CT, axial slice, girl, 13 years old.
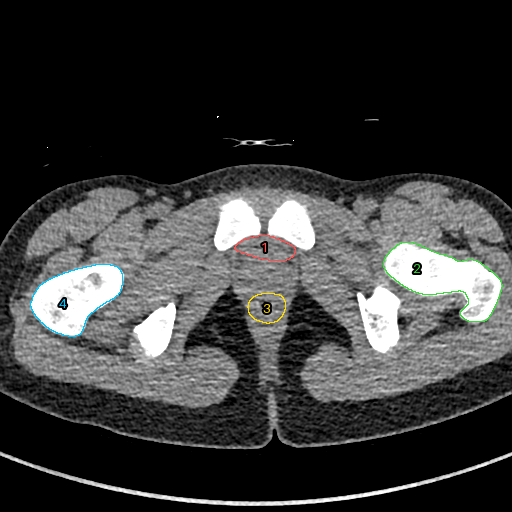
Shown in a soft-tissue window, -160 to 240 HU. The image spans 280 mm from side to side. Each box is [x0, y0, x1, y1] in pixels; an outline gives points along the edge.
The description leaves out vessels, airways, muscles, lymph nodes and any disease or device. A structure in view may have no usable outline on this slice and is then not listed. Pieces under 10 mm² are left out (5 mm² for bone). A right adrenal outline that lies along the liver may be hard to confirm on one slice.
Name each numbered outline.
1: urinary bladder
2: left proximal femur
3: rectum
4: right proximal femur
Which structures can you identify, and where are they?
Urinary bladder: outline 258,235 273,236 291,244 295,248 293,256 286,260 268,260 242,253 234,248 235,245 241,240
Rectum: outline 261,293 274,293 279,294 283,297 285,301 285,309 282,316 277,321 266,323 254,319 249,314 247,307 249,300 253,296
Right proximal femur: outline 95,264 110,264 120,269 122,285 118,295 92,312 78,335 57,333 40,322 30,306 38,286 64,272
Left proximal femur: outline 401,242 419,244 458,261 473,259 491,270 500,279 502,287 489,317 484,321 464,319 460,311 468,303 468,299 462,291 422,294 408,289 391,277 384,269 383,261 389,251
Other bones: outline 171,302 175,307 175,317 168,344 165,349 158,355 147,355 145,352 146,350 140,343 137,334 134,331 134,328 155,310 160,307 165,307; outline 236,199 241,199 253,210 253,214 259,221 260,229 257,234 247,235 231,246 223,250 219,250 214,243 214,237 220,221 220,213 222,211 221,207 231,200; outline 288,200 295,201 305,209 314,233 314,243 308,249 298,247 285,238 270,234 268,232 268,223 270,219 277,208; outline 378,286 387,289 400,301 396,315 399,337 396,343 385,352 374,349 369,342 357,299 357,295 360,293 367,300 373,295 374,290
Skin surface: outline 255,163 299,166 353,180 406,173 441,174 478,184 509,203 510,397 441,423 367,441 323,447 295,447 275,442 255,449 211,449 120,435 54,417 1,395 0,242 1,236 29,206 56,188 91,178 130,175 167,183 229,166